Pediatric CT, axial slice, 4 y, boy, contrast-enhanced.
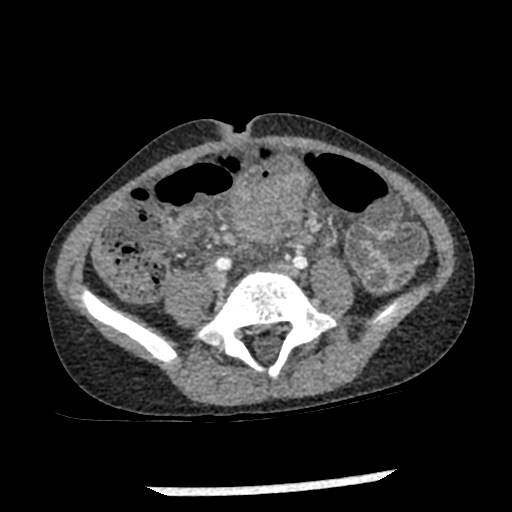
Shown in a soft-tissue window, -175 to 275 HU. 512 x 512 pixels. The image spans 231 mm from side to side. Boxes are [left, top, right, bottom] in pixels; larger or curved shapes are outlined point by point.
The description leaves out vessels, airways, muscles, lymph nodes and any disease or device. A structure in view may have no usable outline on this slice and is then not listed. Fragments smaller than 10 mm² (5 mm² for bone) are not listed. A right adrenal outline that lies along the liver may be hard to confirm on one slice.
Anatomy:
- Large intestine: outline 140,184 147,187 165,219 166,253 172,266 162,296 147,308 133,307 118,297 99,278 90,258 93,240 109,213 130,189; outline 309,150 337,152 370,166 387,180 387,192 361,213 351,214 329,202 312,179 309,209 293,235 269,245 251,243 239,236 230,225 227,208 230,194 243,174 252,166 272,159 293,159 303,166 302,155
- Small intestine: outline 255,144 280,146 286,152 280,157 253,163 245,169 229,190 215,233 209,239 183,246 172,245 168,219 150,191 149,182 208,154; outline 392,192 398,194 418,215 429,234 431,250 428,259 414,271 405,286 385,295 372,295 362,287 351,270 344,255 343,240 348,226 357,216
- Bones: outline 85,291 89,292 110,309 161,338 175,352 175,357 169,361 159,359 126,333 94,317 88,311 82,299; outline 256,272 287,276 319,313 335,321 335,325 311,340 295,345 275,376 269,373 269,369 278,359 284,340 293,327 290,321 248,324 233,332 261,370 226,353 224,347 207,343 198,335 216,317 241,281; [375, 304, 396, 321]
- Skin surface: outline 276,113 312,118 353,136 417,176 446,203 465,233 473,261 473,296 459,335 435,363 411,379 374,393 316,407 276,413 170,417 129,413 99,401 70,376 52,340 43,276 46,256 56,234 101,184 141,148 168,130 195,120 243,124